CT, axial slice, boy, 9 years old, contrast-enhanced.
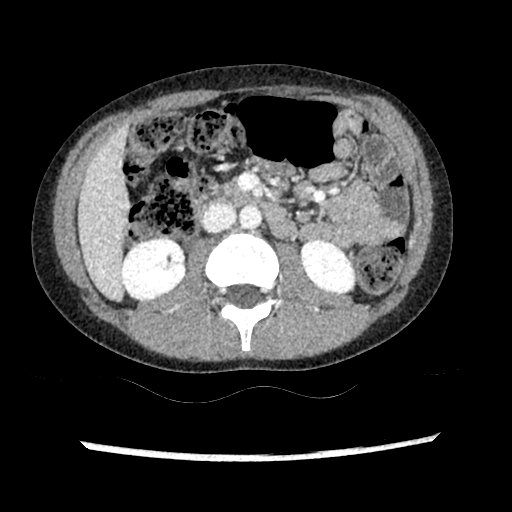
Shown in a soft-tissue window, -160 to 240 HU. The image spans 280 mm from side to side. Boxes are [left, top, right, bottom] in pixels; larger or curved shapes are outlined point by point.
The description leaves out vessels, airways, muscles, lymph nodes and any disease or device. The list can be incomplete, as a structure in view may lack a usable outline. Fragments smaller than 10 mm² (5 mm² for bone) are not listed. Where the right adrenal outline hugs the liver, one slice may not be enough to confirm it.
Structures:
Liver: outline 127,123 129,126 120,161 127,197 119,266 123,296 119,301 112,301 96,288 84,265 78,231 78,203 90,161 110,136; about 18.7 cm² on this slice
Large intestine: outline 254,93 332,102 339,111 332,123 335,159 305,168 262,159 240,145 223,154 206,156 190,150 184,138 179,136 155,158 146,178 133,187 127,184 121,168 133,124 156,112 178,110 191,114 206,107 219,109 225,102; outline 177,153 192,160 199,174 208,174 216,182 205,189 195,202 193,216 198,225 198,234 184,241 168,236 149,237 137,241 125,250 125,228 131,202 148,190 162,163 170,155; [353, 236, 406, 295]; about 56.7 cm² on this slice
Right kidney: outline 158,238 170,239 182,249 185,262 183,277 172,289 157,297 137,299 131,296 124,286 122,263 128,252 136,244; about 9.4 cm² on this slice
Duodenum: outline 225,182 235,183 241,191 250,196 279,204 285,209 286,215 278,221 270,222 264,217 261,210 253,203 246,203 235,207 226,202 217,202 211,204 198,219 196,217 196,207 200,198 211,188; about 4.6 cm² on this slice
Spinal canal: [228, 283, 260, 308]
Small intestine: outline 343,108 352,108 368,118 391,142 399,157 409,191 410,215 405,234 398,234 379,244 355,244 348,251 324,239 301,242 274,237 269,231 271,224 297,213 307,213 315,218 326,194 319,186 310,184 294,197 279,197 250,165 250,157 305,170 332,164 337,158 334,122; about 37.1 cm² on this slice
Left kidney: [301, 240, 354, 293]; about 6.5 cm² on this slice
Skeleton: outline 232,234 244,234 259,238 274,252 278,271 273,284 268,289 263,289 252,283 234,283 222,288 206,274 206,263 210,254; outline 269,300 273,301 269,312 266,316 258,320 254,324 251,331 249,348 247,350 244,350 242,348 242,341 237,326 231,320 225,318 222,315 222,309 226,305 232,305 240,309 249,309
Outer skin contour: outline 244,64 288,64 322,70 373,84 399,99 426,130 447,175 453,216 447,267 430,301 408,325 375,347 337,363 297,371 213,373 170,371 139,363 107,349 79,331 54,306 40,284 32,258 32,218 40,184 50,162 70,134 112,100 169,76 203,68